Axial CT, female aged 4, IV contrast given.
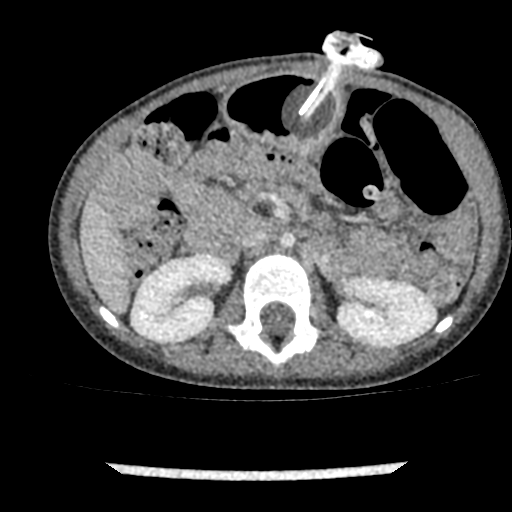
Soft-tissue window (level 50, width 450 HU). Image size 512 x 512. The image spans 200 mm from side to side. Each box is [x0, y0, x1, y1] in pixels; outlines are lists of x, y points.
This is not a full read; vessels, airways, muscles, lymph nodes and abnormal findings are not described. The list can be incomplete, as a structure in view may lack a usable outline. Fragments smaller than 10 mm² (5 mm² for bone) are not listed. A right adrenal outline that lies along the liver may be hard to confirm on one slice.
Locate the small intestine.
Outline 235,136 251,144 286,152 313,167 321,191 310,193 308,202 335,221 343,246 359,226 389,230 392,223 376,211 388,191 413,211 429,218 442,218 457,212 471,193 477,216 475,252 466,241 457,241 451,247 448,264 429,269 423,275 422,284 370,274 352,274 332,281 320,271 305,241 295,232 296,210 273,191 260,191 246,200 246,208 254,219 239,226 218,251 211,254 192,251 186,245 183,233 188,221 188,203 180,194 163,191 133,222 119,229 91,191 99,170 122,149 130,149 164,170 173,170 204,148 213,145 227,147; 35.9 cm².
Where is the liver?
Outline 89,195 106,213 121,248 127,282 127,302 124,311 120,314 109,308 98,295 84,263 80,239 81,220; 5.5 cm².
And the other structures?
- Large intestine: outline 165,193 175,194 185,202 186,220 181,236 165,259 135,287 130,287 120,236 148,210 159,196; outline 194,89 209,90 217,96 221,120 231,134 227,145 213,143 201,147 172,168 163,167 131,146 132,131 146,113 165,100; outline 362,85 375,86 405,97 431,116 467,180 467,194 458,209 442,216 421,213 401,196 385,168 383,194 375,205 368,208 350,207 324,188 318,171 320,156 338,130 349,93; outline 462,242 467,244 471,255 469,275 457,297 446,304 440,305 435,302 428,293 424,282 425,277 432,270 447,268 452,263 452,249 454,246; 36.4 cm²
- Right kidney: outline 188,255 212,256 230,267 226,281 216,285 199,283 178,292 183,298 194,295 206,297 213,306 211,323 200,333 178,342 155,341 140,335 130,320 139,287 166,262; 9.0 cm²
- Duodenum: outline 262,222 275,224 282,226 284,228 278,231 258,229 250,232 241,241 237,256 233,261 229,261 221,255 220,251 222,247 238,229 247,224; 1.2 cm²
- Stomach: outline 281,71 318,74 333,81 341,92 342,107 338,121 311,158 248,137 233,128 224,117 224,97 232,87 256,76; 11.8 cm²
- Spinal canal: outline 271,301 282,301 289,305 294,316 293,322 289,328 280,332 273,332 268,330 262,324 260,320 260,310 265,304
- Left kidney: outline 352,276 391,279 419,289 435,306 434,325 422,335 396,345 374,345 360,341 345,331 337,321 337,309 346,300 343,284; 8.3 cm²
- Bones: [99, 307, 118, 327]; outline 275,254 290,257 303,268 310,293 308,319 317,330 315,343 309,351 295,353 277,365 260,352 245,349 228,328 230,325 241,324 245,319 243,295 249,269 258,260 with a hole 274,300 289,305 296,317 293,329 295,335 278,354 258,335 262,329 260,310; [436, 317, 452, 332]
- Skin surface: outline 293,53 325,55 331,60 369,72 394,73 446,99 469,118 487,149 510,205 506,209 511,239 510,274 479,322 453,349 425,369 384,385 317,392 214,389 158,377 125,363 84,329 68,307 54,275 48,227 54,194 66,166 81,144 107,119 173,82 225,62